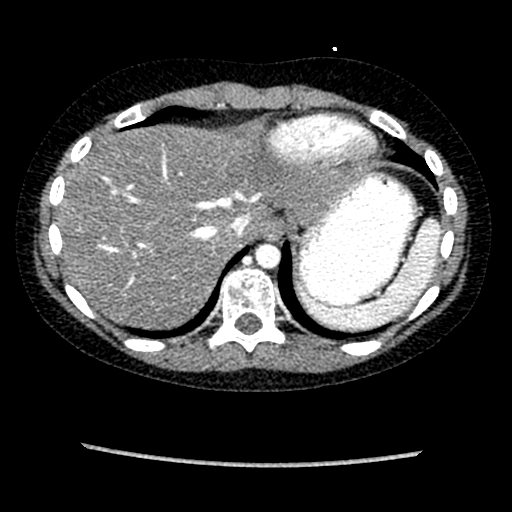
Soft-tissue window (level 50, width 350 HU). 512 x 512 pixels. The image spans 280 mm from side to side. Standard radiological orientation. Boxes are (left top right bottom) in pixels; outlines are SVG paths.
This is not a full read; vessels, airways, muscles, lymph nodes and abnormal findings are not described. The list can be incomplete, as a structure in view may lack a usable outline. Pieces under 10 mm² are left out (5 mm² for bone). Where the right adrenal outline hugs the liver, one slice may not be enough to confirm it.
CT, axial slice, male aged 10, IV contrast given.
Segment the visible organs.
Liver: outline M160 125L189 126L230 136L274 166L294 174L351 176L352 179L317 217L304 226L282 206L269 208L250 237L227 262L207 299L192 317L172 328L145 329L106 317L81 292L64 260L59 214L68 179L94 148L122 132Z. Right lung at (146 107 180 123); outline M212 297L214 298V302L211 308L201 320L197 321V318Z. Spinal canal at (236 314 260 333). The esophagus is at (261 218 284 240). Heart at outline M315 110L344 112L365 120L381 134L384 143L382 153L356 167L312 171L288 165L267 151L264 136L272 122L291 114Z. Left lung: outline M286 247L289 251V259L291 263V288L293 290V295L298 305L307 318V321L305 322L300 321L293 314L285 303L280 292L278 275L280 272L282 254Z; outline M398 141L404 144L423 160L431 173L430 178L416 167L397 161L394 158V155L396 153V143Z. The spleen is at outline M428 218L439 223L434 266L417 299L396 318L372 329L344 331L320 323L305 308L298 294V287L314 302L332 308L355 307L379 297L399 272L421 225Z. Stomach at outline M371 171L387 174L409 189L417 205L413 231L395 272L379 290L352 304L322 302L306 291L300 279V240L362 175Z. The skeleton is at (48 225 61 253); (49 176 64 204); outline M67 285L71 286L82 296L92 313V317L86 315L81 311L70 299L66 291Z; (70 137 91 161); outline M136 105H139L140 113L144 118L134 123L118 127L115 124L116 118L122 112Z; (125 339 163 351); outline M246 269L261 271L276 288L273 324L284 339L281 343L269 340L258 341L250 351L235 340H228L210 347L209 340L223 325L221 297L224 296L221 290L225 279L234 272Z with a hole M242 313H254L261 319L263 327L251 335L243 334L233 325L236 318Z; (342 341 379 355); outline M376 110L384 113L394 120L401 127L405 136L402 138L392 135L372 122L370 120V117L371 114Z; outline M434 286L438 288V293L433 301L416 316L410 318L411 314L413 313L421 298L431 287Z; (425 150 442 175); (440 231 453 257); (443 188 457 214). Outer skin contour: outline M316 56L367 62L406 79L441 110L470 150L487 194L491 243L481 289L463 320L432 347L396 367L346 383L283 392L212 391L157 381L98 361L58 335L39 315L22 283L16 259L15 220L22 182L30 161L64 110L104 77L152 60L194 57L275 62Z.